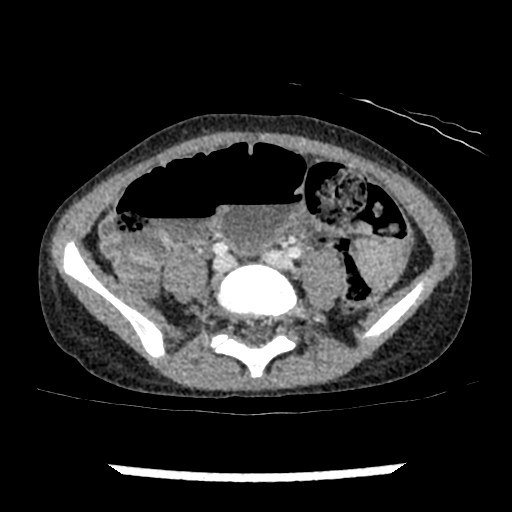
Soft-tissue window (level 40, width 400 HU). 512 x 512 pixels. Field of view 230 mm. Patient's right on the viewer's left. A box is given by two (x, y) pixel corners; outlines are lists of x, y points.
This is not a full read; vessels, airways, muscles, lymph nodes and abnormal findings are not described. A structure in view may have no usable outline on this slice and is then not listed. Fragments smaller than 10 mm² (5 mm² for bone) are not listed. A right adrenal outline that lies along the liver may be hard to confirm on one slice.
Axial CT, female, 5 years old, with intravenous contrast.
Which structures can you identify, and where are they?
[{"structure": "small intestine", "location": ["outline (411, 240) (413, 243) (403, 271) (390, 288) (379, 297) (377, 288) (362, 272) (352, 246) (359, 241) (403, 244)"]},
{"structure": "large intestine", "location": ["outline (246, 140) (285, 146) (305, 158) (306, 170) (319, 161) (339, 162) (356, 168) (378, 182) (403, 209) (412, 227) (408, 240) (358, 239) (350, 247) (361, 274) (376, 291) (375, 302) (369, 308) (348, 316) (344, 314) (342, 291) (345, 278) (338, 257) (327, 247) (316, 245) (301, 223) (278, 245) (252, 257) (239, 254) (217, 231) (207, 244) (170, 251) (161, 263) (160, 287) (153, 299) (136, 296) (118, 283) (113, 264) (100, 248) (99, 224) (119, 191) (132, 179) (159, 164)"]},
{"structure": "bones", "location": ["outline (69, 242) (73, 242) (90, 272) (112, 295) (138, 312) (158, 329) (161, 334) (164, 350) (162, 355) (154, 357) (149, 354) (130, 321) (111, 302) (64, 270) (64, 250)", "outline (221, 334) (225, 334) (229, 339) (230, 338) (251, 349) (259, 349) (280, 335) (292, 341) (295, 345) (291, 349) (280, 352) (273, 356) (264, 366) (261, 375) (253, 377) (249, 367) (244, 362) (232, 355) (217, 352) (211, 345) (212, 339)", "outline (248, 265) (262, 265) (282, 276) (291, 287) (295, 304) (287, 311) (275, 316) (253, 312) (237, 312) (225, 307) (219, 299) (223, 280) (234, 270)", "outline (420, 283) (422, 285) (422, 289) (418, 296) (398, 319) (377, 335) (367, 336) (365, 334) (389, 309) (404, 298)"]},
{"structure": "skin surface", "location": ["outline (217, 113) (301, 115) (342, 126) (400, 158) (442, 195) (459, 219) (467, 238) (471, 287) (461, 326) (435, 360) (401, 379) (348, 391) (284, 397) (194, 399) (141, 393) (109, 383) (91, 373) (56, 342) (42, 312) (38, 283) (40, 247) (55, 212) (90, 178) (146, 138) (180, 121)"]}]